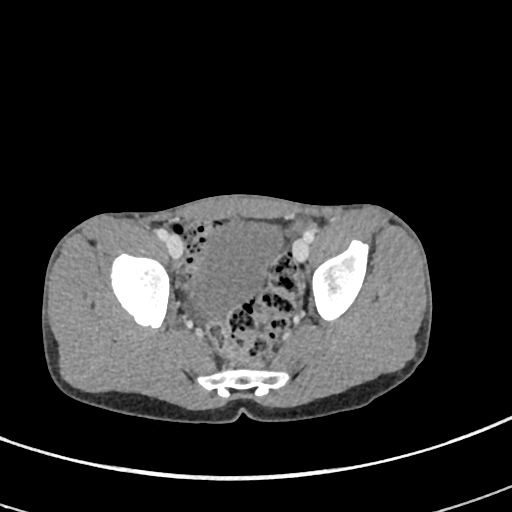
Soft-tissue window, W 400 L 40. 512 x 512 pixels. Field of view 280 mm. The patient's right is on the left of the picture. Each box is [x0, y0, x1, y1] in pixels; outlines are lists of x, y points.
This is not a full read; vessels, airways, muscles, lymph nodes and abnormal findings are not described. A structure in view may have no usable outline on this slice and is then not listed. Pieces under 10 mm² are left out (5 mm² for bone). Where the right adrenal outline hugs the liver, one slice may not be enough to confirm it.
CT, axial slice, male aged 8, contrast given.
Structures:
Small intestine: outline 176,218 240,219 238,223 215,229 206,238 197,261 191,303 187,309 183,309 178,305 173,285 173,273 184,251 184,240 179,235 168,231 164,226 167,220
Urinary bladder: outline 253,222 272,223 280,228 283,241 277,256 251,293 227,314 207,317 198,313 193,304 194,287 208,239 222,228 245,226
Large intestine: outline 287,248 291,249 300,265 302,289 293,321 273,345 272,357 258,367 245,366 222,357 205,332 206,324 225,321 252,294 264,274
Bones: outline 122,254 154,260 167,275 169,282 167,306 164,317 157,327 138,323 122,306 114,292 112,265 116,258; [199, 370, 287, 396]; outline 354,240 367,246 365,273 361,286 350,305 340,315 334,319 325,319 316,307 312,288 314,273 323,263 344,252
Skin surface: outline 224,194 258,194 310,205 372,204 398,216 421,243 431,283 429,340 415,370 396,387 362,407 283,423 245,418 227,423 169,423 114,413 69,397 50,375 42,341 44,279 56,245 75,226 99,214 161,211